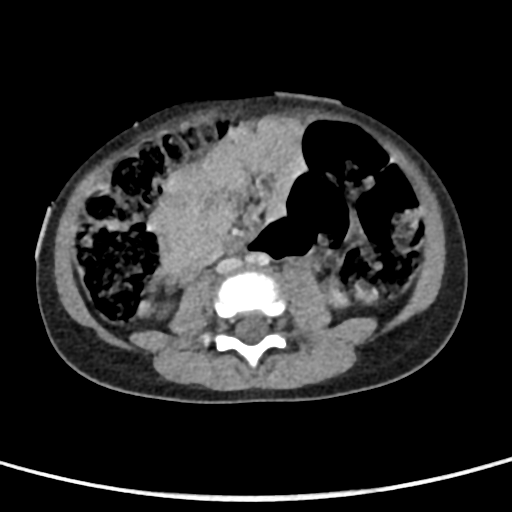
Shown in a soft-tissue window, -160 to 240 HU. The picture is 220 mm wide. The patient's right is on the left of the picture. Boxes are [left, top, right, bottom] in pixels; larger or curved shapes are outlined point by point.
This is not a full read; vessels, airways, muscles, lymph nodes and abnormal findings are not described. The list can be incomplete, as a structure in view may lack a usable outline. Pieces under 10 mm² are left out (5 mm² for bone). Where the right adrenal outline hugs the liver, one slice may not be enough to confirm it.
CT, axial slice, female, 3 years old, contrast given.
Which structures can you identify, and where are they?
[{"structure": "large intestine", "location": ["outline 231,115 241,116 242,124 220,142 190,153 182,165 172,167 164,183 163,194 148,214 147,220 156,230 162,249 161,266 144,295 149,303 149,312 128,323 112,323 103,319 88,299 71,246 72,229 80,218 84,196 106,177 116,160 128,155 152,135 188,122", "outline 315,118 346,120 366,130 388,150 415,188 425,220 425,240 420,248 421,261 416,274 408,287 394,299 373,305 343,305 330,293 331,272 327,265 273,261 264,254 251,253 245,247 265,222 283,214 292,181 305,168 299,148 300,134 306,123"]},
{"structure": "small intestine", "location": ["outline 268,115 293,117 301,122 297,147 303,166 287,188 281,213 267,220 265,218 276,177 246,167 247,185 237,199 238,213 228,230 234,236 242,235 246,229 251,232 241,249 218,258 175,291 159,287 149,293 162,267 164,251 158,230 148,218 164,196 165,184 171,174 203,156 249,120"]},
{"structure": "left kidney", "location": ["[329, 296, 337, 306]"]},
{"structure": "skeleton", "location": ["[215, 273, 284, 317]", "outline 220,335 234,337 242,343 249,346 254,346 258,344 268,335 278,335 283,338 285,341 285,345 283,347 268,347 259,356 255,365 252,365 245,356 234,348 219,350 217,347 216,338"]},
{"structure": "outer skin contour", "location": ["outline 270,90 311,92 340,100 400,134 433,166 453,200 467,251 465,302 453,333 430,361 392,383 311,401 184,403 131,395 87,379 57,352 39,307 36,248 44,216 53,199 71,174 94,151 141,118 188,100"]}]